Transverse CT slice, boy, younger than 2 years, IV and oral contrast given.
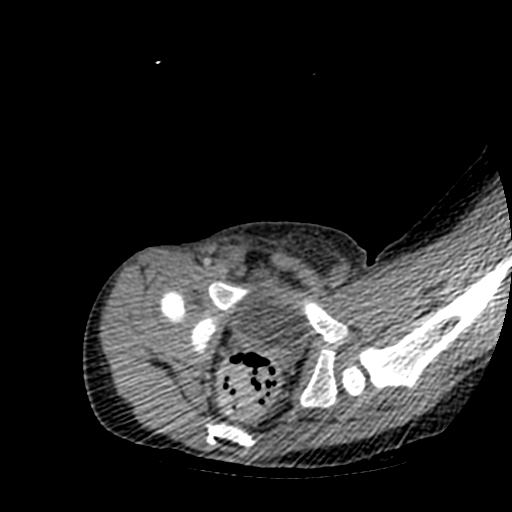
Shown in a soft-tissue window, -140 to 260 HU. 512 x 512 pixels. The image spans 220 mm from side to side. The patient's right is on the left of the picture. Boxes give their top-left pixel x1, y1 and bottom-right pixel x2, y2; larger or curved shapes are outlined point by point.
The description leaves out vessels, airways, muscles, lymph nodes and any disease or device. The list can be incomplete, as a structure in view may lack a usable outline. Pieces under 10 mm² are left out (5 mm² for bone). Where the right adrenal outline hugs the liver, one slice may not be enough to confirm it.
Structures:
Urinary bladder: outline [260, 280, 267, 280, 287, 290, 301, 304, 307, 324, 308, 344, 305, 350, 295, 357, 283, 356, 268, 347, 245, 341, 235, 330, 234, 324, 240, 303, 256, 288]; 7.5 cm²
Rectum: outline [243, 342, 270, 350, 292, 363, 291, 371, 283, 373, 282, 391, 265, 419, 254, 425, 245, 425, 222, 416, 215, 396, 218, 362]; 8.6 cm²
Right femoral head: x1=161 y1=292 x2=185 y2=320; 1.0 cm²
Left proximal femur: outline [429, 319, 441, 323, 449, 331, 450, 339, 446, 347, 423, 369, 416, 386, 375, 387, 360, 398, 347, 393, 342, 384, 341, 371, 355, 358, 361, 348, 385, 348]; 8.5 cm²
Other bones: x1=191 y1=318 x2=215 y2=351; outline [207, 424, 213, 426, 223, 424, 226, 426, 236, 428, 250, 436, 253, 443, 249, 446, 246, 446, 231, 438, 214, 435, 212, 438, 215, 443, 211, 444, 207, 441, 207, 437, 209, 435]; x1=209 y1=283 x2=246 y2=309; x1=300 y1=350 x2=338 y2=407; outline [307, 303, 314, 303, 331, 318, 345, 326, 346, 333, 340, 339, 334, 342, 330, 343, 325, 340, 324, 336, 316, 331, 310, 323, 310, 320, 305, 312, 305, 306]; outline [510, 257, 510, 265, 497, 288, 498, 291, 478, 311, 473, 321, 464, 328, 465, 331, 461, 331, 453, 340, 450, 331, 441, 322, 432, 317, 439, 310, 462, 295, 467, 288, 476, 283, 487, 273, 493, 271, 498, 264]
Skin surface: outline [483, 154, 493, 165, 507, 213, 511, 241, 510, 290, 505, 317, 487, 362, 448, 423, 440, 430, 366, 459, 326, 465, 313, 463, 305, 467, 262, 467, 203, 457, 173, 447, 152, 447, 117, 435, 99, 419, 86, 386, 83, 359, 86, 328, 103, 286, 130, 257, 149, 248, 198, 242, 243, 224, 285, 222, 313, 224, 342, 232, 364, 251, 367, 262, 372, 264, 424, 216]